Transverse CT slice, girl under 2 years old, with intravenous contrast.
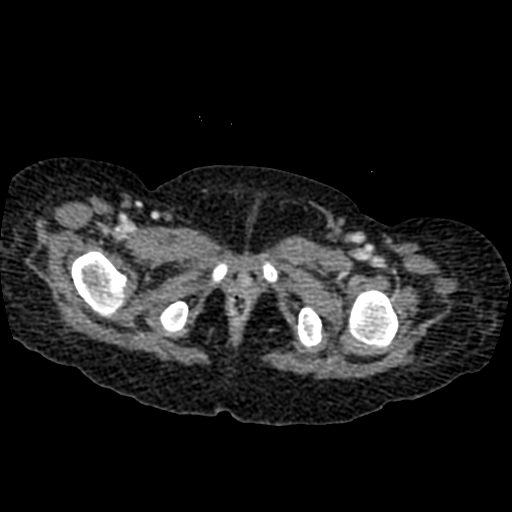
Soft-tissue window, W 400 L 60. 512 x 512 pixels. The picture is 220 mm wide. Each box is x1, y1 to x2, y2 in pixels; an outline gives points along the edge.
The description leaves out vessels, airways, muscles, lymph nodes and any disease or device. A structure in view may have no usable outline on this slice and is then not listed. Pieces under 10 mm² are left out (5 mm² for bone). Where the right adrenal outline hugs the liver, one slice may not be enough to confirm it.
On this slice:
[{"structure": "rectum", "location": ["x1=229 y1=293 x2=249 y2=321"]},
{"structure": "right proximal femur", "location": ["x1=72 y1=251 x2=125 y2=315"], "area": "about 4.4 cm² on this slice"},
{"structure": "left proximal femur", "location": ["x1=349 y1=291 x2=397 y2=344"], "area": "about 3.9 cm² on this slice"},
{"structure": "other bones", "location": ["x1=160 y1=301 x2=187 y2=331", "x1=213 y1=264 x2=226 y2=281", "x1=263 y1=263 x2=276 y2=281", "x1=297 y1=307 x2=321 y2=346"]},
{"structure": "outer skin contour", "location": ["outline [55, 157, 110, 162, 152, 183, 209, 165, 270, 167, 327, 184, 380, 220, 441, 217, 471, 226, 494, 245, 510, 267, 510, 303, 493, 349, 478, 369, 429, 394, 333, 424, 264, 425, 222, 415, 173, 413, 107, 389, 26, 347, 15, 335, 1, 304, 0, 239, 4, 212, 1, 208, 14, 179, 23, 169]"]}]